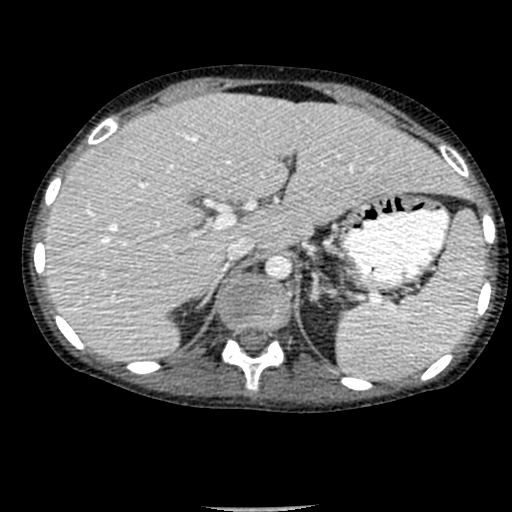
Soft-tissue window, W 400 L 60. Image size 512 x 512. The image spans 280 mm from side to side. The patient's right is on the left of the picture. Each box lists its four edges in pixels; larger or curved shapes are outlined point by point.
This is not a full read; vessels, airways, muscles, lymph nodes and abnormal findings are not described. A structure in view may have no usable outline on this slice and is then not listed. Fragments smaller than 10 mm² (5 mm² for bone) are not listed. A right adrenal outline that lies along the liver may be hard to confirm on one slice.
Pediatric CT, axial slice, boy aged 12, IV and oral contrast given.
On this slice:
Spinal canal at left=240, top=330, right=267, bottom=351. Liver: outline (211, 93) (351, 107) (430, 147) (466, 185) (472, 194) (471, 199) (443, 192) (407, 189) (392, 189) (374, 195) (323, 223) (227, 260) (198, 295) (182, 302) (173, 313) (180, 340) (170, 354) (140, 360) (119, 360) (101, 355) (81, 339) (63, 316) (48, 285) (47, 237) (58, 196) (75, 166) (117, 131) (176, 104). Spleen at outline (463, 208) (469, 208) (479, 221) (485, 263) (477, 303) (461, 334) (430, 363) (408, 373) (374, 374) (338, 365) (335, 340) (343, 314) (353, 306) (394, 304) (418, 292) (434, 273) (453, 217). The stomach is at outline (396, 192) (423, 194) (440, 201) (449, 212) (445, 237) (429, 267) (412, 282) (391, 290) (360, 287) (352, 283) (344, 271) (339, 249) (340, 224) (348, 213) (362, 204). Skeleton at left=34, top=243, right=45, bottom=272; left=45, top=178, right=60, bottom=204; outline (56, 316) (63, 318) (75, 332) (83, 344) (83, 346) (80, 349) (72, 344) (62, 333) (56, 323); outline (108, 118) (110, 118) (116, 124) (117, 127) (115, 131) (96, 144) (89, 143) (88, 139) (92, 132); left=128, top=361, right=159, bottom=374; outline (230, 340) (237, 344) (242, 353) (253, 359) (265, 354) (268, 351) (267, 348) (270, 344) (273, 342) (277, 342) (283, 354) (283, 358) (277, 365) (266, 366) (260, 372) (257, 379) (256, 388) (249, 388) (247, 386) (247, 379) (243, 369) (234, 363) (225, 361) (223, 358) (222, 354) (227, 343); left=342, top=377, right=370, bottom=390; outline (447, 354) (451, 356) (447, 365) (434, 376) (427, 379) (422, 379) (422, 375) (428, 368) (442, 356); outline (442, 146) (445, 146) (445, 151) (449, 148) (453, 150) (461, 158) (467, 169) (468, 174) (466, 176) (458, 173) (447, 162) (440, 148); left=477, top=283, right=490, bottom=314; left=483, top=215, right=494, bottom=242. Outer skin contour at outline (223, 64) (317, 68) (382, 84) (429, 108) (466, 146) (493, 191) (510, 235) (510, 292) (489, 341) (457, 380) (445, 387) (403, 399) (341, 411) (284, 413) (212, 409) (178, 405) (122, 389) (72, 368) (49, 346) (32, 316) (22, 281) (24, 227) (32, 199) (45, 173) (82, 126) (125, 90) (162, 74).